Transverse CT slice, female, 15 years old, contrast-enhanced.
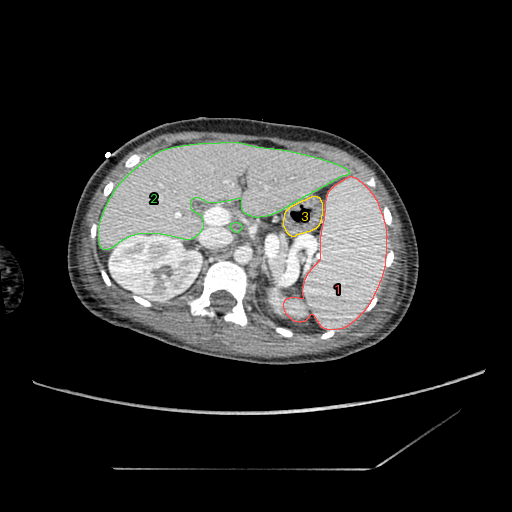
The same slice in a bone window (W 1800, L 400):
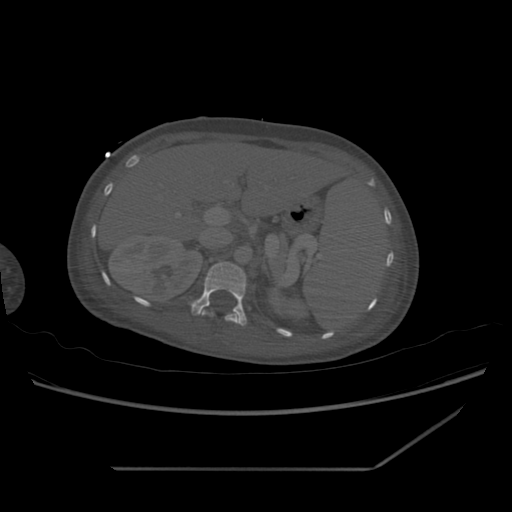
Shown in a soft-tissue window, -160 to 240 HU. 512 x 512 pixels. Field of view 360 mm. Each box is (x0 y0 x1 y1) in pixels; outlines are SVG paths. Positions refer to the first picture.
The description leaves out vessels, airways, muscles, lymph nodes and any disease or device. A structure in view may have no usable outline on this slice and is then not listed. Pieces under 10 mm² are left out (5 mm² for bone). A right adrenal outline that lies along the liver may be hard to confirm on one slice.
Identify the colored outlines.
1: spleen
2: liver
3: stomach
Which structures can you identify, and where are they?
- Spinal canal: (211 291 233 309)
- Liver: outline M220 142H238L305 154L338 164L350 172L266 216L244 213L239 198L206 202L195 197L190 207L203 219V228L195 237L183 239L159 233H138L111 248L100 247L98 227L103 210L115 188L133 169L167 148Z; (229 222 242 232)
- Gallbladder: (192 199 204 210)
- Spleen: outline M349 176L357 178L370 190L383 215L387 237L381 280L368 306L346 327L323 328L312 314L305 321H294L285 313L283 302L289 297H303L304 279L320 258L327 193Z
- Stomach: (283 196 322 236)
- Pancreas: outline M280 232L284 233L287 240V248L285 251L286 265L283 273L280 276H276L274 273L272 263L280 247V241L278 236Z
- Left adrenal gland: (259 256 269 278)
- Right kidney: outline M139 235L170 237L202 256L198 275L184 291L168 299H152L129 291L116 282L108 267L110 255L118 245Z
- Left kidney: (267 287 281 314)
- Skeleton: (91 224 96 237); (102 271 110 285); (104 182 113 195); (126 155 139 167); (134 296 150 306); outline M220 261L229 262L238 266L245 274L246 286L241 301L246 318V323L244 325L224 318L227 314L233 312L232 309L238 303L236 298L226 289H217L209 295V305L205 306L203 309L212 313V315L208 313L203 315L200 313L194 314L192 312L190 303L201 296L204 290V281L209 269Z; (276 328 292 337); (322 330 333 339); (367 178 374 186); (367 298 376 310); (383 208 391 224); (386 251 393 266)
- Outer skin contour: (1 246 23 305); outline M192 118H243L322 130L354 144L380 166L405 207L413 228L418 259L413 296L403 317L389 334L370 347L341 359L265 365L216 357L165 343L110 323L82 303L68 271V242L86 184L103 160L129 140L162 124Z